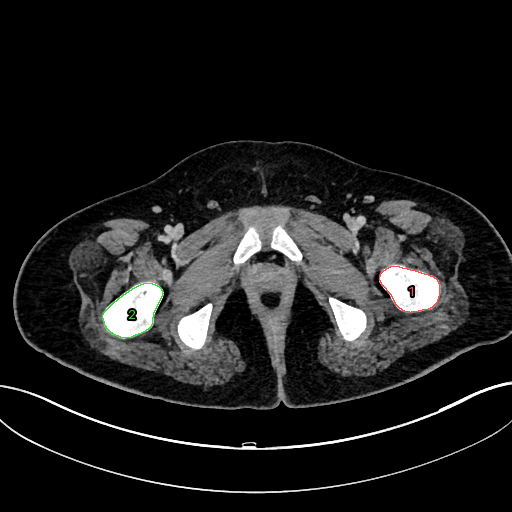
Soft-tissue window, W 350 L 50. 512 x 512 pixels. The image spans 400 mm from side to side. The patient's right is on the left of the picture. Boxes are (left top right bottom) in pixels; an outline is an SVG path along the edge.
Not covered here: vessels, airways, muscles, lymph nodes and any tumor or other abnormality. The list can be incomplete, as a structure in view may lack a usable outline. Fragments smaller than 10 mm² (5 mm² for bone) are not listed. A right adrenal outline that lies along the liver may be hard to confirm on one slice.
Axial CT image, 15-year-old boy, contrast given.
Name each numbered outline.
1: upper left femur
2: upper right femur
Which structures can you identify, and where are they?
Upper right femur: outline M143 283L155 284L161 288L163 293L153 313L151 326L145 331L131 337L125 338L113 334L104 325L102 318L103 312L123 294Z. The upper left femur is at outline M390 266H399L415 270L436 278L439 283V296L437 302L428 309L418 311L409 312L399 308L379 280L380 273Z. The remaining bones are at outline M208 304H211L212 308L205 339L200 347L192 348L181 339L178 333V325L182 318L197 312Z; outline M251 228L257 234V238L260 242V248L243 262L235 263L233 258L238 246L245 234Z; outline M277 227H280L295 244L302 255L300 260H293L283 252L272 247L274 231Z; outline M330 298H333L353 308L361 310L364 314L366 318V326L356 338L352 340L345 339L335 320L333 310L329 302Z. Body surface (skin) at outline M237 140L310 144L369 168L426 182L466 200L487 218L510 248L511 334L499 341L475 347L418 379L375 395L317 407L278 405L269 409H209L136 395L87 377L41 353L24 339L14 316V287L26 256L49 229L87 206L150 182L191 154Z.